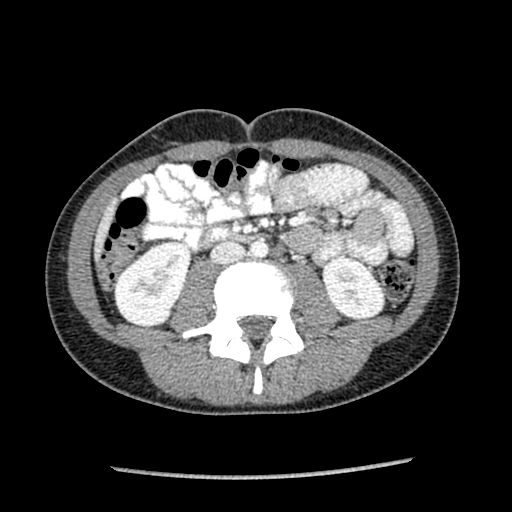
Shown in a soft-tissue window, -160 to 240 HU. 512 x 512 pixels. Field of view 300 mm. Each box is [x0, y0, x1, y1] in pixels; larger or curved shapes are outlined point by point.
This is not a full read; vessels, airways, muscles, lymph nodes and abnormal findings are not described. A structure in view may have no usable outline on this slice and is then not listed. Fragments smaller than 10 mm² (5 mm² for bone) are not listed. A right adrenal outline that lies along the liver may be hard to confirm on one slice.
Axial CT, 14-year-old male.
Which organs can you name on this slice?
Liver, large intestine, right kidney, small intestine, duodenum and left kidney.
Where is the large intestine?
Outline 128,196 141,197 147,204 147,215 139,230 137,253 117,274 113,288 106,292 100,283 99,264 118,206; outline 250,146 261,150 261,158 245,182 231,191 220,191 209,180 198,175 192,168 192,164 196,160 218,160 223,157 234,156 239,149; [272, 154, 306, 172]; [379, 256, 414, 305].
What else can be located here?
- Liver: outline 114,197 117,199 116,206 107,227 101,254 98,261 96,261 94,245 96,232 111,200
- Right kidney: outline 173,241 185,243 190,251 181,289 165,321 155,326 136,325 124,318 118,309 115,299 118,278 147,251
- Small intestine: outline 263,161 279,168 285,176 301,174 319,163 342,163 361,170 368,178 370,189 381,191 404,209 413,235 412,252 405,257 389,252 377,265 370,265 353,255 330,257 321,266 308,255 295,257 282,240 286,230 309,224 337,232 353,225 354,221 349,216 330,208 308,208 213,222 201,230 196,249 177,238 147,241 143,238 143,230 151,213 148,199 136,192 121,194 139,176 153,172 162,163 171,162 189,164 195,176 221,195 228,196 242,189
- Duodenum: outline 215,226 222,226 228,228 235,233 241,235 266,233 269,235 269,237 257,238 249,242 223,240 208,247 204,247 202,245 204,234 208,229
- Left kidney: outline 340,258 353,258 376,280 384,299 383,307 376,315 362,319 349,317 341,313 332,303 323,281 323,273 325,266 330,261
- Bones: outline 254,261 274,266 282,276 279,279 285,280 280,290 282,293 289,292 292,298 289,315 303,348 269,363 264,361 266,344 272,339 270,330 278,318 273,315 251,314 236,320 242,330 240,339 247,344 250,352 246,362 213,355 210,351 210,333 184,337 184,332 206,326 216,317 214,290 224,274 231,268; [254, 368, 262, 393]
- Skin surface: outline 281,108 317,110 355,126 405,160 436,192 451,219 459,254 457,304 440,344 419,367 396,383 349,403 304,413 188,413 133,399 95,380 61,344 46,300 48,245 67,201 108,158 169,116 186,110 214,109 252,118